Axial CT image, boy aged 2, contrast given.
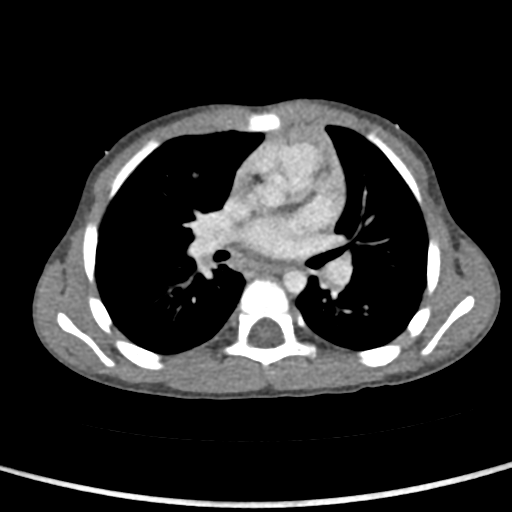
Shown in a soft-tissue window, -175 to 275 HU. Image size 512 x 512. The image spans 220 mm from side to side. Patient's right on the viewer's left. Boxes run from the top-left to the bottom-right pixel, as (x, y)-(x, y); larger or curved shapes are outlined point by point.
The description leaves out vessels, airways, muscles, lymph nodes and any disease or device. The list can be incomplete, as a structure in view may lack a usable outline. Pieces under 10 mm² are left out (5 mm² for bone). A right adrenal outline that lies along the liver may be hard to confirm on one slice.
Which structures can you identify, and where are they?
The spinal canal is at outline (263, 320) (269, 320) (276, 324) (279, 328) (279, 341) (272, 347) (262, 348) (257, 346) (252, 341) (250, 335) (251, 328) (255, 324). Right lung: outline (229, 131) (260, 134) (261, 140) (235, 169) (222, 205) (209, 211) (194, 208) (193, 218) (182, 224) (191, 231) (192, 239) (185, 254) (195, 268) (178, 286) (185, 289) (198, 274) (210, 281) (215, 270) (226, 266) (243, 278) (241, 293) (220, 328) (205, 341) (173, 353) (152, 351) (120, 330) (100, 295) (96, 280) (96, 251) (102, 222) (123, 184) (146, 158) (166, 142) (182, 136). The left lung is at outline (331, 126) (358, 134) (387, 159) (417, 204) (427, 237) (425, 285) (417, 308) (394, 337) (367, 349) (339, 345) (322, 336) (307, 323) (296, 303) (312, 279) (324, 294) (321, 302) (333, 309) (335, 317) (353, 314) (352, 309) (338, 304) (354, 273) (352, 252) (356, 248) (384, 244) (390, 239) (363, 241) (359, 238) (376, 217) (375, 213) (364, 216) (368, 196) (365, 184) (355, 228) (348, 233) (337, 230) (348, 202) (348, 182) (328, 132). Heart: outline (296, 143) (316, 147) (331, 161) (342, 181) (343, 198) (331, 238) (325, 246) (296, 261) (270, 259) (249, 251) (235, 240) (229, 225) (228, 205) (240, 169) (256, 150) (269, 144). The thymus is at outline (289, 125) (311, 126) (321, 130) (327, 136) (331, 143) (341, 166) (343, 176) (332, 159) (323, 150) (312, 143) (270, 142) (263, 144) (267, 138) (267, 134) (270, 131). Esophagus at (247, 259)-(282, 275). Skeleton: outline (59, 313) (64, 314) (82, 333) (88, 336) (103, 354) (112, 361) (113, 365) (106, 365) (86, 342) (76, 335) (65, 331) (57, 321) (57, 316); outline (89, 225) (94, 226) (96, 231) (96, 244) (91, 280) (89, 279) (86, 273) (83, 259) (84, 236) (86, 229); (89, 298)-(110, 332); outline (150, 142) (155, 142) (157, 144) (128, 173) (114, 193) (111, 195) (112, 184) (117, 175) (123, 167); outline (118, 341) (127, 342) (155, 354) (158, 357) (157, 361) (161, 365) (161, 367) (157, 369) (151, 369) (142, 367) (134, 363) (120, 351) (116, 344); outline (256, 280) (274, 283) (283, 291) (287, 300) (286, 312) (291, 317) (294, 338) (302, 345) (313, 347) (313, 352) (303, 355) (287, 355) (264, 365) (260, 361) (244, 355) (231, 354) (226, 351) (238, 341) (239, 316) (243, 312) (241, 308) (242, 297) (249, 285) with a hole (263, 316) (272, 318) (280, 325) (285, 338) (282, 345) (263, 349) (250, 347) (246, 344) (246, 336) (250, 327); (249, 114)-(279, 130); outline (389, 345) (398, 346) (399, 352) (391, 361) (386, 364) (379, 366) (369, 366) (361, 361) (362, 357) (360, 353) (367, 350) (372, 350) (375, 348) (380, 348); outline (371, 134) (389, 148) (406, 167) (417, 186) (420, 198) (419, 199) (386, 154) (369, 137); (408, 308)-(429, 336); outline (468, 296) (471, 296) (474, 300) (472, 307) (467, 312) (455, 319) (448, 326) (430, 352) (423, 354) (422, 351) (445, 323) (453, 310) (461, 301); (427, 242)-(440, 292). Outer skin contour: outline (300, 98) (335, 101) (377, 114) (400, 127) (421, 147) (451, 214) (487, 257) (497, 278) (498, 309) (482, 339) (455, 362) (412, 381) (299, 397) (190, 399) (140, 393) (89, 379) (55, 358) (36, 331) (34, 293) (48, 258) (74, 215) (86, 180) (104, 153) (134, 128) (177, 110) (207, 104) (253, 105).